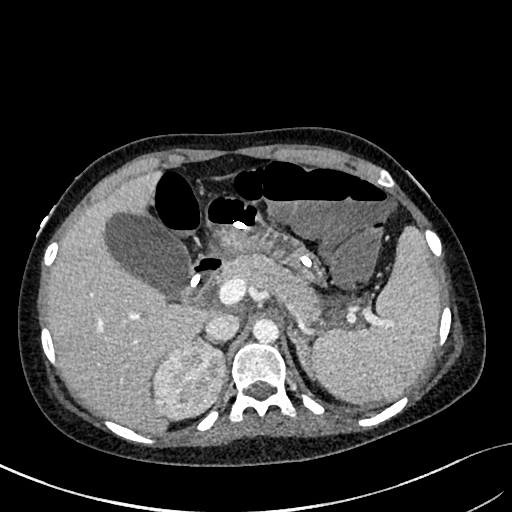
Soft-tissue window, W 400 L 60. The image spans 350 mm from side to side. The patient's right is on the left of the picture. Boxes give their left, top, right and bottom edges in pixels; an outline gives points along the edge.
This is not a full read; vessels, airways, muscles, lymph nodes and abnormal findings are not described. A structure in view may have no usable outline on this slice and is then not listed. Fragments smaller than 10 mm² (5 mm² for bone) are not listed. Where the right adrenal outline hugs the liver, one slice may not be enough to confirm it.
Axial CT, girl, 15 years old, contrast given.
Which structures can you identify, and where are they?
[{"structure": "liver", "location": ["outline (155, 171) (160, 171) (144, 212) (119, 210) (105, 219) (102, 227) (105, 249) (121, 269) (147, 284) (168, 304) (190, 304) (213, 313) (196, 337) (168, 350) (153, 372) (153, 400) (167, 421) (159, 433) (106, 419) (76, 398) (59, 369) (47, 317) (51, 273) (68, 231) (105, 195) (130, 180)"]},
{"structure": "gallbladder", "location": ["outline (119, 211) (140, 214) (157, 222) (185, 248) (191, 265) (190, 277) (178, 303) (167, 301) (151, 285) (124, 270) (110, 255) (104, 240) (104, 224) (110, 215)"]},
{"structure": "large intestine", "location": ["outline (165, 170) (174, 170) (182, 173) (192, 184) (199, 202) (202, 217) (200, 227) (192, 236) (186, 239) (170, 231) (153, 211) (154, 189)", "outline (279, 159) (306, 168) (333, 168) (355, 174) (381, 187) (397, 200) (398, 206) (385, 220) (372, 275) (362, 288) (354, 291) (339, 288) (319, 255) (315, 241) (270, 221) (262, 200) (252, 203) (234, 192) (232, 180) (238, 171)"]},
{"structure": "right kidney", "location": ["outline (194, 340) (202, 340) (223, 353) (225, 369) (221, 391) (216, 400) (201, 413) (186, 419) (170, 419) (156, 403) (153, 391) (154, 374) (161, 359) (168, 352)"]},
{"structure": "duodenum", "location": ["outline (208, 252) (214, 252) (224, 259) (221, 269) (216, 278) (206, 287) (195, 302) (185, 303) (181, 299) (186, 293) (190, 284) (192, 265) (197, 258) (205, 255)"]},
{"structure": "stomach", "location": ["outline (212, 235) (217, 237) (224, 244) (233, 248) (237, 252) (237, 256) (233, 259) (228, 259) (215, 251) (206, 251) (205, 246)"]},
{"structure": "small intestine", "location": ["outline (216, 195) (234, 196) (256, 206) (272, 228) (302, 241) (321, 260) (327, 277) (327, 289) (316, 287) (295, 270) (269, 255) (258, 252) (239, 254) (234, 247) (211, 231) (205, 221) (205, 207)"]},
{"structure": "pancreas", "location": ["outline (247, 254) (267, 256) (301, 277) (320, 299) (322, 312) (319, 319) (308, 325) (289, 303) (267, 289) (263, 291) (258, 289) (244, 277) (235, 276) (222, 282) (218, 280) (226, 261) (234, 261) (238, 256)"]},
{"structure": "spinal canal", "location": ["left=246, top=380, right=275, bottom=399"]},
{"structure": "left adrenal gland", "location": ["outline (287, 327) (294, 328) (311, 346) (309, 359) (310, 367) (315, 379) (310, 376) (302, 367) (298, 357) (296, 346) (287, 335)"]},
{"structure": "spleen", "location": ["outline (409, 225) (420, 231) (429, 248) (440, 293) (439, 326) (431, 358) (419, 379) (400, 395) (378, 403) (345, 401) (330, 393) (316, 376) (312, 367) (314, 343) (332, 329) (354, 330) (378, 323) (376, 301) (392, 273) (399, 237)"]},
{"structure": "bones", "location": ["outline (44, 329) (46, 329) (49, 333) (54, 352) (54, 360) (52, 362) (46, 355) (42, 345) (41, 336) (42, 331)", "left=44, top=243, right=58, bottom=265", "outline (106, 422) (112, 422) (127, 428) (134, 433) (151, 440) (151, 442) (140, 442) (125, 438) (111, 430) (106, 424)", "outline (213, 411) (217, 412) (217, 417) (214, 422) (205, 430) (198, 429) (198, 425)", "outline (249, 344) (271, 346) (280, 355) (285, 366) (283, 384) (285, 394) (293, 408) (294, 415) (284, 413) (277, 404) (270, 404) (261, 416) (253, 406) (248, 405) (241, 412) (242, 418) (240, 420) (233, 421) (231, 419) (232, 407) (238, 395) (238, 389) (232, 375) (233, 363) (236, 354) with a hole (257, 379) (274, 385) (278, 389) (277, 392) (263, 401) (243, 395) (241, 390)", "outline (303, 395) (306, 395) (320, 405) (323, 408) (323, 411) (320, 414) (316, 414) (306, 407) (303, 402)", "outline (404, 398) (406, 399) (404, 406) (398, 412) (388, 418) (373, 425) (361, 425) (359, 423) (360, 420) (371, 418)", "left=378, top=170, right=393, bottom=186", "left=425, top=230, right=441, bottom=255", "left=439, top=308, right=450, bottom=343"]},
{"structure": "skin surface", "location": ["outline (302, 126) (341, 130) (375, 144) (423, 187) (443, 214) (465, 253) (483, 313) (485, 357) (475, 384) (455, 402) (418, 423) (360, 447) (296, 463) (275, 462) (245, 467) (145, 463) (98, 451) (60, 431) (36, 403) (24, 375) (18, 343) (18, 302) (24, 270) (38, 230) (69, 185) (104, 154) (142, 138)"]}]